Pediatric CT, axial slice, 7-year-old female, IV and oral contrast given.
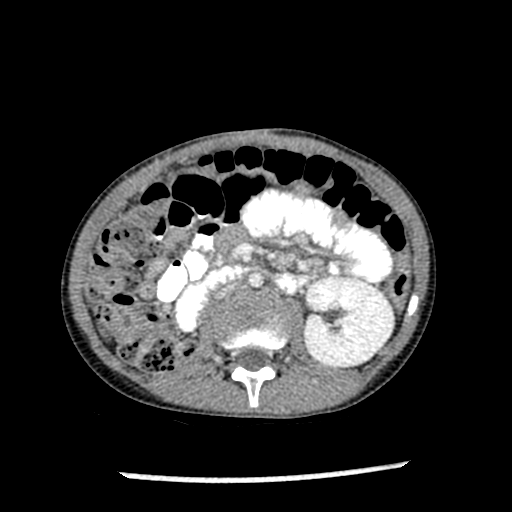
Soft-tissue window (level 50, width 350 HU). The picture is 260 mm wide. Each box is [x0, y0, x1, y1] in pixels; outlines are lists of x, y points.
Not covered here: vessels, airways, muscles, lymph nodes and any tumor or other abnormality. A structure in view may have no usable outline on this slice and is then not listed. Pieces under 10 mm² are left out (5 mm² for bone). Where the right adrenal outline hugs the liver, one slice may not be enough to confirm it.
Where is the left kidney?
Outline 328,277 361,280 377,289 393,309 394,327 390,336 370,359 359,365 326,365 315,360 306,348 304,324 309,314 320,316 334,331 338,330 344,316 344,310 340,307 311,311 306,304 305,295 309,286.
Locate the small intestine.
Outline 187,166 196,169 210,167 217,176 239,170 262,172 282,189 303,183 321,202 343,214 358,228 377,230 393,258 390,276 383,283 373,283 352,275 328,275 325,270 328,261 346,259 312,244 305,233 288,239 246,239 227,256 217,252 210,261 209,269 184,288 174,303 173,317 177,327 187,336 179,341 170,338 143,318 138,289 142,272 152,255 154,220 172,194 167,176 171,171; [270, 270, 316, 296].
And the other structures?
- Duodenum: outline 225,265 250,265 263,268 263,270 247,273 215,288 205,300 197,326 190,332 184,331 179,326 175,314 175,306 180,296 188,286 198,282 208,272
- Large intestine: outline 155,180 164,182 170,195 158,209 150,227 151,252 137,285 141,318 176,343 190,337 199,340 197,350 188,361 160,378 133,369 107,347 94,325 83,292 86,266 98,232 131,208 140,191; outline 239,144 282,146 338,158 350,164 399,214 407,230 412,259 410,286 401,312 394,309 385,290 394,275 396,261 377,227 367,229 357,225 344,212 324,202 303,181 281,187 261,169 237,169 218,174 211,165 194,165 204,152
- Skeleton: outline 254,329 259,331 268,330 270,332 275,332 275,334 280,339 283,338 285,341 283,345 277,349 270,349 252,343 238,347 226,347 224,345 232,344 232,340 239,335 245,334 248,331; outline 266,366 273,370 274,376 271,379 265,379 261,383 257,397 257,405 254,407 250,405 248,389 246,385 242,381 233,379 231,375 237,367 242,367 248,371 256,372; [408, 296, 417, 314]
- Outer skin contour: outline 264,128 302,130 325,137 377,162 410,192 425,217 435,251 435,295 423,334 391,379 359,403 333,413 292,419 238,419 178,413 135,401 109,386 89,367 66,328 61,279 72,236 98,195 119,175 142,160 195,138